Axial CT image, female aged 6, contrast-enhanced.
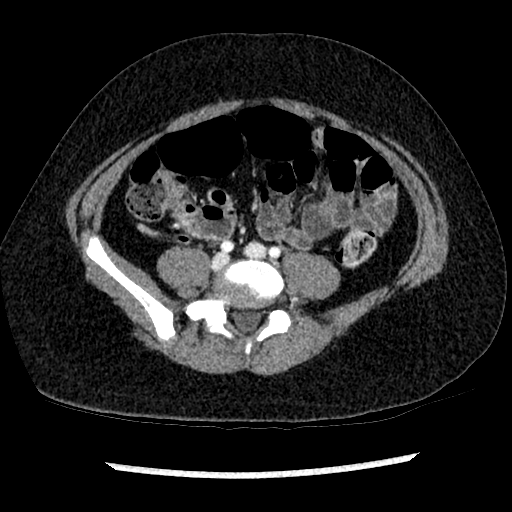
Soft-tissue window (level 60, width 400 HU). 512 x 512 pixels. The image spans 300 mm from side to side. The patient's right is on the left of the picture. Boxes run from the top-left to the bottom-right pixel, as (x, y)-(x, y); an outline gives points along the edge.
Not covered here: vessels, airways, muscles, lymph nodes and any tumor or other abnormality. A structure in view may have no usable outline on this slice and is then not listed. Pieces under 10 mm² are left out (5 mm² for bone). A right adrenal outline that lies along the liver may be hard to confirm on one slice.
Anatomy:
| Organ or tissue | Where |
|---|---|
| Small bowel | (169, 186)-(237, 240); outline (319, 124) (339, 126) (359, 134) (385, 158) (399, 182) (395, 219) (382, 235) (364, 226) (345, 226) (310, 249) (262, 239) (256, 231) (255, 216) (265, 169) (270, 164) (290, 162) (307, 153) (313, 146) (314, 129) |
| Large bowel | outline (253, 104) (279, 106) (305, 118) (311, 125) (309, 148) (292, 159) (279, 162) (260, 159) (246, 152) (235, 170) (224, 177) (191, 177) (178, 171) (188, 182) (187, 193) (164, 213) (160, 221) (148, 225) (164, 233) (184, 233) (191, 241) (181, 244) (138, 231) (125, 202) (130, 184) (129, 167) (134, 158) (149, 148) (159, 157) (155, 142) (163, 134); (333, 229)-(379, 267) |
| Bone | outline (94, 237) (99, 240) (103, 250) (112, 263) (126, 277) (171, 312) (172, 325) (175, 332) (171, 337) (166, 340) (162, 339) (157, 334) (153, 322) (143, 305) (87, 254) (86, 249) (89, 241); outline (199, 300) (224, 301) (223, 308) (226, 313) (226, 320) (223, 324) (223, 327) (230, 333) (230, 337) (219, 332) (210, 331) (207, 322) (203, 317) (194, 320) (188, 315) (186, 312) (187, 307) (191, 303); (227, 259)-(283, 297); (246, 343)-(251, 352); outline (275, 310) (282, 310) (289, 317) (290, 324) (287, 330) (284, 332) (273, 333) (259, 341) (257, 337) (261, 331) (268, 325) (269, 315) |
| Body surface (skin) | outline (223, 32) (310, 34) (367, 52) (395, 70) (419, 92) (459, 146) (497, 226) (509, 273) (509, 288) (499, 326) (489, 346) (461, 375) (432, 396) (403, 407) (349, 419) (305, 423) (213, 423) (80, 411) (52, 401) (34, 382) (19, 351) (1, 298) (1, 236) (69, 126) (105, 84) (135, 61) (164, 46) (195, 36) |